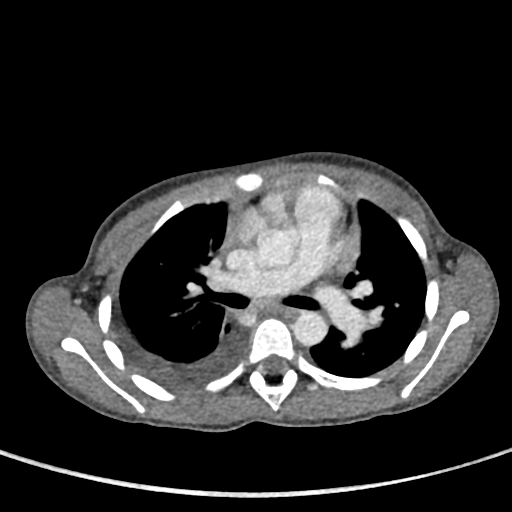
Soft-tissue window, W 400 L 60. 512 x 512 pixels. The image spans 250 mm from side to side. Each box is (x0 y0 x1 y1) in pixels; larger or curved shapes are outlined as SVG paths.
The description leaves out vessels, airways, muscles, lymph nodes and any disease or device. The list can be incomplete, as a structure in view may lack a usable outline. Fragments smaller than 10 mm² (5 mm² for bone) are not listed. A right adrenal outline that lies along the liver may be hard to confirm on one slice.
Transverse CT slice, female aged 5, with contrast.
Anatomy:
Spinal canal: (264 356 284 373)
Right lung: outline M213 204H221L225 208L221 242L215 247L213 239L209 238L204 259L197 258L190 268L200 281L189 280L185 284V292L179 297L188 305L172 311L168 317L188 314L204 302L219 307L223 316L217 339L210 351L196 359H168L145 344L128 323L120 300L122 280L137 254L171 218L193 206Z
Left lung: outline M363 202L387 215L415 251L425 279V296L419 324L401 354L380 369L353 377L328 371L315 359L312 350L322 346L330 331L336 330L342 335L337 341V352L343 358L346 353L358 350L366 335L384 324L388 306L398 309L402 305L398 301L366 305L375 290L373 279L359 278L358 263L362 257L363 239L360 204Z; (346 276 354 285)
Heart: outline M291 185L320 186L347 199L358 229L355 261L346 275L334 283L281 294L245 293L235 286L225 267L226 257L236 241L240 215L259 195Z
Thymus: outline M244 194H251V197L243 206L238 215L236 222L235 239L231 246L225 249H221L226 238L230 207L232 202L235 198Z
Esophagus: (277 307 298 320)
Bones: outline M67 337L75 339L82 346L91 360L105 376L120 389L135 399L143 407L144 410L142 412L138 411L127 399L108 385L84 357L73 351L65 350L62 347L61 343Z; (99 296 110 332); (103 340 123 369); outline M133 375H138L152 381L173 397L169 400H161L146 393L135 384L132 379Z; outline M177 201L183 206V208L166 219L153 231L155 225L160 218Z; outline M240 364L242 365L241 372L228 384L216 390H211L207 388V386L211 382L227 376Z; (236 174 261 190); (250 319 293 362); outline M289 370H292L296 374L295 383L287 395L278 404V407L275 410L252 386L250 382V376L253 372L257 371L261 375L267 386L277 387L283 384V378Z; outline M300 357L310 365L335 376L356 379L374 378L379 380L374 385L351 390H343L333 386H326L318 382L311 375L300 368Z; (318 175 334 185); outline M399 219L406 220L417 231L425 246V258L419 254L410 241L400 225L398 220Z; outline M460 310L467 312L469 316L468 320L451 331L430 367L411 389L408 395L406 397H403L401 395L402 391L419 374L431 359L452 316Z; (404 331 426 362); (425 281 438 319)
Skin surface: outline M315 151L366 158L402 176L420 193L442 225L474 248L491 269L499 301L495 325L476 359L447 390L410 411L345 425L293 428L253 424L230 431L205 432L129 423L107 417L69 396L45 374L27 338L26 313L30 300L44 283L73 271L83 262L99 227L121 203L140 190L179 174Z